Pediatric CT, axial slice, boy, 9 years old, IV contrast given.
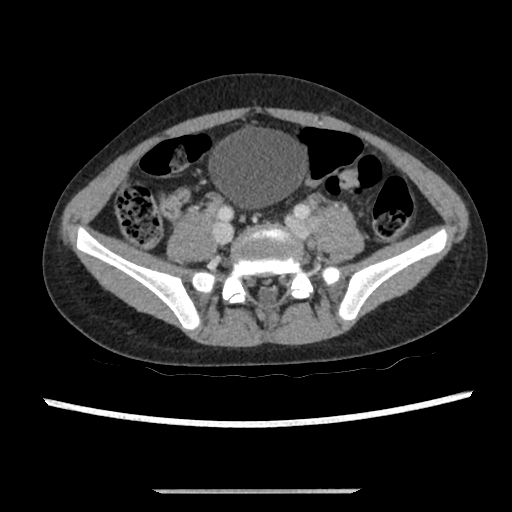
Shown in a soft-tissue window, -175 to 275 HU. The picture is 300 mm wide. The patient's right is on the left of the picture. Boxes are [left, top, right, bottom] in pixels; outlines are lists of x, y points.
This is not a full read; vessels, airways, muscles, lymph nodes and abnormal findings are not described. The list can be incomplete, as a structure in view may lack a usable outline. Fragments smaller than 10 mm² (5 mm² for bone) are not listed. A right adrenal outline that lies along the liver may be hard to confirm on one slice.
Structures:
Large bowel: outline 127,182 141,183 147,186 153,194 164,235 152,249 143,250 134,246 123,237 118,228 114,213 113,197 118,188; outline 199,131 207,132 212,139 212,146 200,162 191,165 176,175 166,178 145,175 137,168 136,163 138,159 162,140 172,136; [173, 185, 191, 207]; outline 303,125 346,131 360,137 365,142 361,154 373,153 382,164 383,173 379,181 364,195 355,197 352,190 357,183 357,173 356,169 349,165 328,175 317,185 307,186 305,181 309,173 308,151 297,137; outline 391,174 399,174 407,180 413,194 416,209 405,230 396,239 385,242 374,233 371,221 371,208 385,178. Small bowel at outline 163,193 171,194 180,206 182,210 182,215 179,219 175,221 169,221 165,219 160,213 158,208 158,198; outline 351,166 355,170 356,178 355,184 351,190 349,192 343,190 340,194 335,196 328,194 324,189 324,180 336,172. Bladder: outline 246,126 272,128 288,134 303,147 307,160 305,175 296,189 258,209 236,206 214,185 208,173 209,157 218,143. The bone is at outline 79,228 84,229 101,245 125,260 179,278 193,304 199,323 192,329 185,328 170,307 141,282 114,265 78,249 77,237; outline 197,273 206,273 213,276 213,283 209,291 201,291 195,287 192,279 194,275; outline 289,258 298,263 299,269 309,280 312,290 308,296 299,298 292,295 293,290 291,288 291,283 296,275 294,272 274,273 267,271 256,272 239,277 238,279 245,292 243,301 231,302 228,298 224,299 222,292 225,281 232,274 234,265 240,260 253,261 275,259 283,261; [262, 229, 284, 239]; [323, 268, 339, 283]; outline 442,229 445,231 446,240 441,250 414,261 384,280 365,299 354,318 344,319 339,314 340,306 350,280 356,272 399,255. Body surface (skin) at outline 239,73 292,76 335,90 413,138 450,169 473,201 487,247 481,285 457,316 411,343 364,357 315,364 225,368 172,367 124,357 96,344 66,320 46,288 42,256 50,219 67,185 90,159 161,100 202,80.